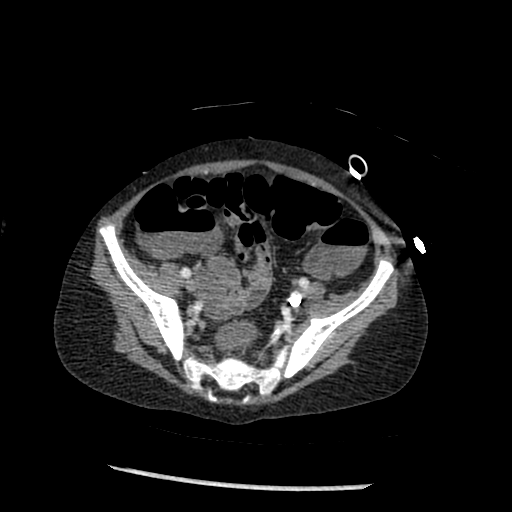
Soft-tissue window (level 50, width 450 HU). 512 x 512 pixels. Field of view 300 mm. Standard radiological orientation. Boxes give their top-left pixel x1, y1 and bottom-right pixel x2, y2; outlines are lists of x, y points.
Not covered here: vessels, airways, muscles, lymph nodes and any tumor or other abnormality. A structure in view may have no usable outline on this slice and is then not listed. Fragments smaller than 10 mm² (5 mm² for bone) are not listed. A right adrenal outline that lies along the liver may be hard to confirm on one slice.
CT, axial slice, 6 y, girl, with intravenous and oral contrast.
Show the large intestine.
Outline [158, 183, 165, 183, 173, 190, 182, 210, 204, 208, 212, 213, 222, 236, 222, 247, 216, 254, 231, 260, 237, 268, 238, 287, 213, 317, 203, 314, 202, 299, 195, 293, 198, 284, 194, 273, 205, 264, 201, 257, 185, 253, 174, 259, 152, 258, 134, 239, 132, 209]; x1=213 y1=320 x2=258 y2=352; outline [253, 170, 281, 174, 339, 197, 344, 214, 365, 222, 370, 231, 365, 257, 358, 268, 337, 280, 308, 275, 302, 260, 323, 229, 311, 229, 296, 242, 274, 234, 270, 224, 252, 211, 242, 196, 244, 179].
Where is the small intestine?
Outline [230, 172, 242, 174, 241, 201, 267, 229, 272, 247, 273, 275, 267, 295, 255, 309, 227, 320, 218, 320, 215, 317, 217, 313, 240, 288, 250, 283, 243, 273, 245, 263, 238, 260, 234, 251, 234, 228, 217, 207, 183, 205, 172, 182, 182, 174, 209, 180].
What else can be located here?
Bones: outline [110, 225, 114, 228, 118, 245, 132, 271, 151, 290, 171, 298, 176, 303, 183, 331, 183, 343, 179, 359, 174, 357, 166, 344, 147, 305, 122, 279, 118, 272, 100, 232, 101, 228]; outline [284, 349, 286, 352, 285, 358, 281, 367, 278, 368, 279, 378, 266, 393, 260, 392, 260, 384, 254, 379, 245, 382, 237, 388, 229, 389, 221, 386, 213, 376, 206, 372, 200, 374, 198, 381, 199, 386, 193, 387, 194, 382, 187, 377, 185, 373, 184, 364, 189, 358, 211, 368, 214, 368, 225, 360, 232, 359, 245, 364, 257, 373, 260, 370, 269, 370, 273, 368, 278, 356]; outline [381, 260, 388, 262, 393, 269, 374, 298, 364, 308, 338, 325, 303, 367, 291, 376, 285, 377, 284, 373, 292, 347, 310, 325, 310, 320, 312, 318, 333, 315, 354, 302, 370, 284]
Skin surface: outline [230, 138, 275, 140, 311, 150, 344, 166, 359, 184, 371, 191, 399, 229, 407, 243, 425, 301, 427, 335, 413, 374, 394, 393, 334, 411, 265, 418, 235, 425, 121, 401, 85, 385, 64, 366, 54, 341, 54, 314, 66, 266, 90, 221, 123, 188, 167, 158, 201, 144]